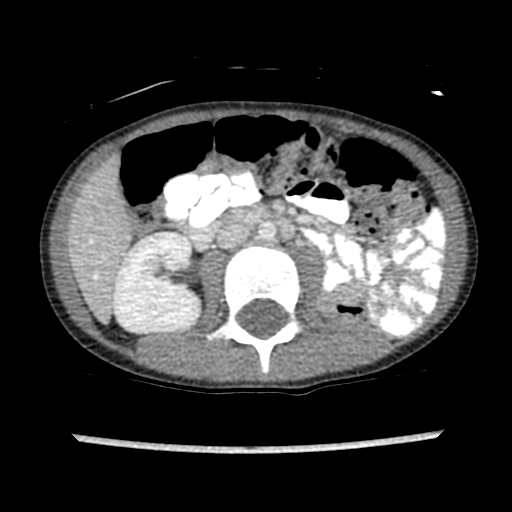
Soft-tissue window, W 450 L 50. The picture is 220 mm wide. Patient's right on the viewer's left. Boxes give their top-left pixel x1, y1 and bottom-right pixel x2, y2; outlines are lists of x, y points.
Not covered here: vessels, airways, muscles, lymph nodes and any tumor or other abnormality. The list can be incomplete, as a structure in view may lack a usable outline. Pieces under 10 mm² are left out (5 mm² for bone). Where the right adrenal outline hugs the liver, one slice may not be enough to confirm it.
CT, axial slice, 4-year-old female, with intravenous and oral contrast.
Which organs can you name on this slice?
Liver, right kidney, large bowel, small bowel, duodenum and vertebral canal.
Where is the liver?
Outline [115, 148, 119, 150, 121, 191, 131, 209, 133, 238, 117, 268, 110, 319, 105, 324, 92, 312, 75, 281, 67, 232, 80, 190].
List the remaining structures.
- Right kidney: outline [164, 230, 179, 231, 189, 239, 191, 259, 182, 275, 199, 296, 199, 316, 192, 325, 181, 329, 133, 333, 119, 324, 114, 313, 116, 278, 132, 246, 144, 236]
- Large bowel: outline [251, 112, 297, 116, 338, 132, 359, 134, 391, 146, 412, 160, 432, 186, 434, 200, 431, 207, 370, 235, 354, 225, 350, 200, 333, 179, 303, 176, 280, 193, 271, 194, 246, 168, 211, 159, 194, 170, 169, 179, 163, 186, 159, 208, 153, 218, 134, 221, 132, 207, 119, 178, 120, 157, 132, 138, 205, 119]; x1=337 y1=298 x2=368 y2=326
- Small bowel: outline [213, 161, 246, 170, 261, 190, 262, 200, 259, 203, 228, 205, 193, 232, 160, 225, 159, 213, 169, 181, 182, 174, 196, 172]; outline [304, 178, 329, 180, 337, 184, 349, 204, 351, 225, 363, 235, 381, 234, 427, 214, 433, 206, 439, 207, 444, 222, 445, 249, 437, 297, 428, 315, 405, 337, 394, 338, 374, 326, 368, 304, 361, 297, 347, 295, 336, 298, 324, 291, 323, 257, 301, 234, 284, 197, 290, 186]
- Duodenum: outline [242, 206, 260, 208, 281, 214, 295, 229, 294, 236, 288, 241, 283, 241, 280, 237, 278, 227, 272, 221, 260, 220, 231, 222, 222, 226, 213, 234, 209, 247, 203, 250, 198, 250, 194, 247, 192, 238, 198, 230, 224, 210]
- Vertebral canal: x1=239 y1=299 x2=285 y2=340
- Bone: outline [248, 247, 266, 247, 287, 254, 294, 263, 299, 286, 293, 308, 293, 320, 299, 329, 288, 341, 276, 343, 272, 347, 266, 372, 262, 370, 259, 353, 253, 345, 223, 335, 208, 338, 229, 320, 230, 308, 224, 292, 227, 265, 238, 252] with a hole [254, 297, 274, 299, 293, 319, 266, 340, 250, 335, 236, 323, 234, 315]
- Body surface (skin): outline [204, 103, 305, 104, 340, 108, 404, 130, 439, 153, 455, 171, 466, 191, 478, 244, 473, 284, 451, 323, 420, 350, 384, 370, 267, 393, 189, 388, 147, 379, 110, 365, 79, 344, 62, 325, 49, 302, 40, 265, 42, 221, 58, 180, 72, 161, 100, 138, 156, 114]